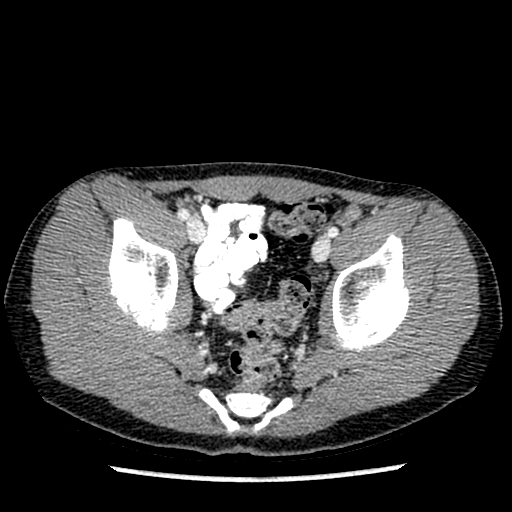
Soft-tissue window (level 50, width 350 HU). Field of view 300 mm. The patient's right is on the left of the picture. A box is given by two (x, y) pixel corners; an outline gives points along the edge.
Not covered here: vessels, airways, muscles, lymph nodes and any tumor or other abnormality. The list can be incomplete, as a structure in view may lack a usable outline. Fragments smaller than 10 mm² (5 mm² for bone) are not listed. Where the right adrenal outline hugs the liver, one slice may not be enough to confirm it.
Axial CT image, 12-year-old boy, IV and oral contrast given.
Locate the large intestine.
Outline (297, 272) (311, 279) (315, 299) (294, 335) (284, 341) (285, 348) (275, 355) (283, 375) (254, 393) (233, 390) (239, 377) (230, 371) (227, 355) (243, 339) (222, 327) (222, 311) (237, 302) (273, 300) (280, 281); (266, 201)-(327, 244).
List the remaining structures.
Small intestine: outline (234, 202) (265, 207) (261, 233) (267, 242) (268, 258) (265, 263) (245, 270) (247, 281) (243, 286) (228, 285) (236, 299) (217, 313) (196, 291) (193, 281) (193, 259) (207, 232) (201, 206) (217, 207)
Bones: outline (119, 218) (130, 221) (142, 239) (167, 249) (174, 255) (178, 275) (175, 301) (166, 312) (167, 323) (161, 330) (139, 325) (133, 312) (129, 309) (125, 312) (110, 292) (112, 283) (109, 262) (114, 221); outline (203, 389) (207, 389) (212, 393) (218, 402) (226, 410) (228, 417) (237, 423) (239, 426) (238, 429) (232, 431) (228, 430) (228, 428) (221, 420) (218, 413) (199, 395) (199, 393); (226, 393)-(269, 417); outline (285, 398) (289, 398) (291, 400) (292, 406) (285, 412) (273, 416) (267, 424) (255, 430) (255, 425) (259, 423) (267, 413) (272, 411); outline (392, 234) (402, 246) (402, 277) (409, 297) (407, 311) (385, 339) (359, 350) (344, 347) (333, 321) (334, 284) (342, 271) (375, 253)
Skin surface: outline (202, 162) (274, 162) (324, 168) (418, 186) (446, 203) (483, 244) (495, 271) (501, 298) (499, 332) (474, 387) (437, 413) (377, 439) (342, 449) (276, 458) (210, 456) (149, 447) (83, 423) (48, 402) (22, 359) (4, 304) (4, 289) (10, 269) (29, 225) (57, 193) (92, 172) (121, 166)